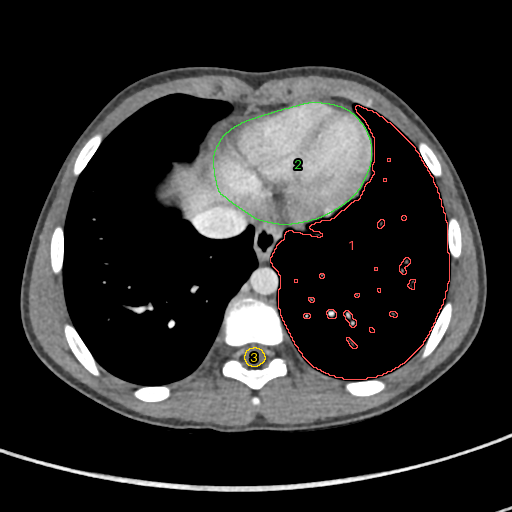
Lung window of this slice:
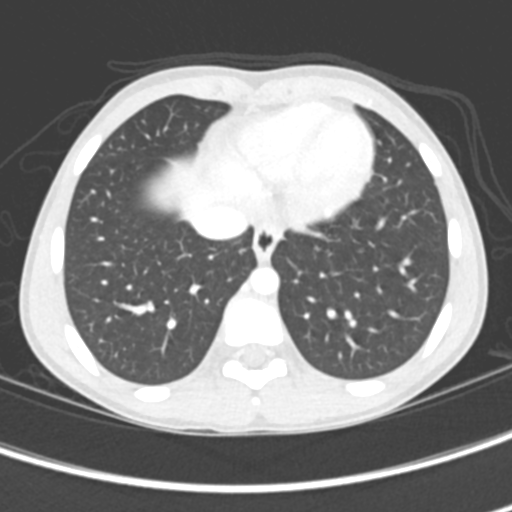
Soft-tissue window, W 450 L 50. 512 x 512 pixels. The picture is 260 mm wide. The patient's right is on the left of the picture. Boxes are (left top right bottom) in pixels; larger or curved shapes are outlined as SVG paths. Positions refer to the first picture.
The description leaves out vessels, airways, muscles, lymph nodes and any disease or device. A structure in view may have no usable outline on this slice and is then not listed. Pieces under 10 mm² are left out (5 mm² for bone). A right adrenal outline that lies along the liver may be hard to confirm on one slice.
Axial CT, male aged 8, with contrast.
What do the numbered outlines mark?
1: left lung
2: heart
3: spinal canal
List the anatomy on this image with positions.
[{"structure": "spinal canal", "location": ["(244 347 265 366)"]},
{"structure": "right lung", "location": ["outline M172 94L218 100L227 103L230 109L207 128L192 157L168 161L167 168L149 186V199L162 210L176 212L180 220L188 222L199 235L211 240H229L252 228L251 249L257 265L225 305L217 332L199 364L180 379L145 385L109 371L80 336L70 316L64 292V231L78 179L102 143L140 109Z with a hole M149 301L154 310L139 315L120 305H140Z"], "area": "88.6 cm²"},
{"structure": "left lung", "location": ["outline M356 105L372 110L390 122L415 147L433 177L447 222L449 281L443 304L429 334L404 363L376 377L343 379L313 367L294 344L278 308L280 276L270 257L288 230L321 236L309 226L333 218L357 200L374 173V138L356 112Z with a hole M406 257L410 262L404 267L406 272L403 274L399 266Z with a hole M346 310L356 321L353 327L343 314Z"], "area": "74.9 cm²"},
{"structure": "heart", "location": ["outline M308 102L341 106L359 119L371 143L367 174L348 201L321 217L291 224L256 219L218 191L213 168L216 146L226 132L241 122Z"], "area": "38.9 cm²"},
{"structure": "esophagus", "location": ["(254 225 279 260)"], "area": "1.6 cm²"},
{"structure": "liver", "location": ["outline M203 153H208L211 156V171L217 193L222 200L188 218L179 206L163 202L158 196V188L176 164L185 163L191 165Z"], "area": "6.6 cm²"},
{"structure": "bones", "location": ["(50 228 63 272)", "outline M66 326L71 327L76 332L90 353L98 372L96 375L90 372L79 361L72 351L65 336Z", "outline M96 136H99L100 140L95 151L84 167L78 173H75L74 165L81 150L92 138Z", "(135 387 168 402)", "outline M274 359H280L283 361L286 367L285 374L268 380L258 389L251 388L242 381L226 376L223 373V368L226 363L233 360L238 362L243 368L247 370H262L266 368Z", "(226 298 282 345)", "(347 380 384 396)", "(420 144 440 175)", "outline M448 304L451 306V315L449 323L436 346L430 353L425 356L423 354L432 333V330L443 309Z", "(448 219 461 256)"]},
{"structure": "skin surface", "location": ["outline M299 66L346 69L380 83L422 120L449 158L477 224L486 270L483 316L465 352L441 376L397 407L356 423L311 431L221 433L203 429H161L128 419L60 379L42 362L28 341L21 317V284L30 241L44 202L83 132L121 91L159 72L186 67L258 72Z"]}]